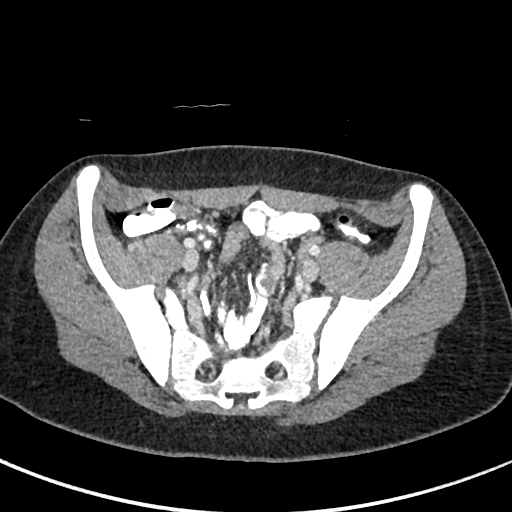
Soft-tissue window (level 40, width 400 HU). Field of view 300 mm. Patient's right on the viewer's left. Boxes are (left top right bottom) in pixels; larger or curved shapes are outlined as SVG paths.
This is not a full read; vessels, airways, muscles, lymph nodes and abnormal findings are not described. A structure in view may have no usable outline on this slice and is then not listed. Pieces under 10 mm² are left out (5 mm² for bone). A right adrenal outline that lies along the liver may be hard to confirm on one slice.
Transverse CT slice, 12-year-old girl, contrast given.
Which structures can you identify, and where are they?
| Structure | Location |
|---|---|
| Large bowel | (122 197 178 237); (332 212 370 245) |
| Small bowel | outline M257 199L279 210L314 214L321 227L318 231L281 242L285 268L262 319L243 349L226 353L216 343L202 309L198 296L199 277L202 273L209 276L211 298L221 299L236 309L243 308L249 302L248 274L265 259L267 250L254 235H250L233 261L227 267H221L217 253L203 250L192 236L176 234L173 227L180 211L179 202L212 214L223 233L229 222L240 220L243 208Z |
| Bone | outline M88 166H95L98 170L91 223L97 252L105 270L114 283L124 289L153 285V296L166 321V290L175 294L183 310L186 329L203 340L211 353L194 370L193 378L198 382L210 384L229 361L259 358L278 342L290 337L295 326L293 310L300 302L323 296L331 298L313 333V370L306 382L309 391L305 396L295 401L274 399L258 408L248 405L249 399L259 395L258 390L226 391L224 396L233 400L229 408L212 400H190L174 388L178 381L172 375L171 347L167 379L161 385L154 378L141 360L122 315L92 271L84 253L76 181Z with a hole M273 360L285 366L287 380H273L264 375V368Z; outline M417 184L429 190L432 200L414 272L404 287L366 324L341 368L320 389L317 359L324 325L343 295L371 300L390 284L399 271L413 229L414 210L410 189Z |
| Body surface (skin) | outline M220 144L282 146L328 152L416 172L446 189L479 232L510 293V394L481 417L413 443L349 457L290 463H243L140 453L58 429L1 401L0 238L21 209L56 173L85 156L143 154Z |